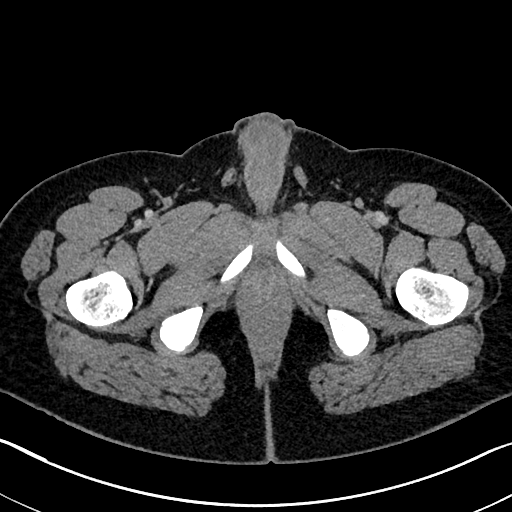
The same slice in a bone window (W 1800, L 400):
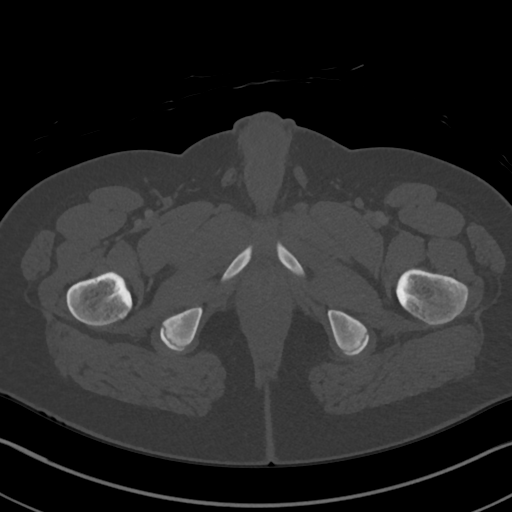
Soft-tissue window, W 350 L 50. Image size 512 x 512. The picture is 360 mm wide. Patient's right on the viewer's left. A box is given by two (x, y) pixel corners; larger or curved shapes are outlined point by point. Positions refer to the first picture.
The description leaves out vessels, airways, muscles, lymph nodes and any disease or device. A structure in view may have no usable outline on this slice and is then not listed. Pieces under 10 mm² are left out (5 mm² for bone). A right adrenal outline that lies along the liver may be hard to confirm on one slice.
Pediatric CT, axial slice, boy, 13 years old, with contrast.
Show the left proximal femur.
Outline (412, 267) (450, 276) (467, 286) (469, 291) (467, 303) (464, 309) (450, 322) (441, 325) (428, 324) (416, 318) (400, 305) (396, 297) (396, 282) (405, 269).
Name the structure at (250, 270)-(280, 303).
Prostate.
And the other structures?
Right proximal femur: outline (107, 270) (113, 270) (125, 279) (133, 300) (130, 314) (124, 319) (104, 326) (91, 326) (78, 321) (70, 314) (66, 306) (65, 295) (67, 289) (75, 282) (96, 276)
Other bones: (160, 307)-(201, 351); outline (249, 246) (251, 247) (251, 256) (245, 266) (238, 273) (229, 279) (222, 279) (224, 272) (235, 257); outline (278, 243) (290, 252) (301, 265) (303, 269) (303, 273) (301, 275) (293, 273) (280, 261) (276, 250) (276, 245); (328, 310)-(369, 355)
Outer skin contour: outline (260, 113) (290, 120) (347, 148) (397, 148) (431, 156) (473, 174) (510, 201) (511, 397) (436, 433) (374, 453) (321, 463) (238, 467) (168, 459) (119, 447) (81, 433) (0, 393) (1, 217) (27, 191) (58, 172) (118, 152) (151, 150) (178, 153) (227, 130) (243, 118)